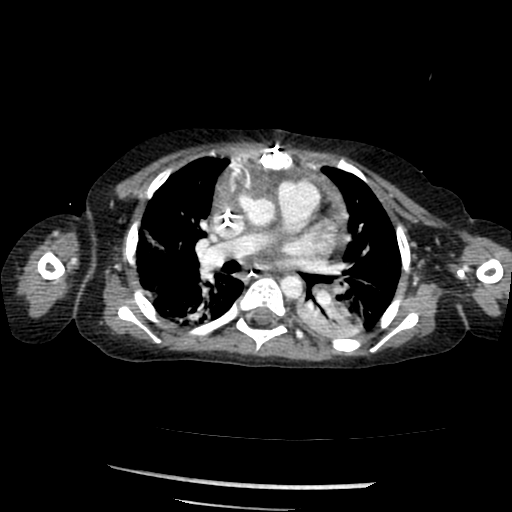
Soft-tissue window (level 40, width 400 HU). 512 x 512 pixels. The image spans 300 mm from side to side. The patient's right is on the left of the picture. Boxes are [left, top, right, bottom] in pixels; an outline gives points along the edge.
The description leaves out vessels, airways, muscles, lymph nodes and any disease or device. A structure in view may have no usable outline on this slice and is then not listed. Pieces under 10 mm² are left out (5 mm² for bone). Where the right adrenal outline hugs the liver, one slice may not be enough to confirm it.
Axial CT image, 6-year-old female, IV and oral contrast given.
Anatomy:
| Label | Position |
|---|---|
| Right lung | outline 201,157 225,158 228,163 215,185 211,210 201,224 205,234 195,246 199,272 204,280 209,281 222,268 229,268 243,284 243,289 218,317 213,318 202,308 182,316 163,316 138,277 136,249 140,223 147,203 169,176 |
| Heart | outline 300,171 320,174 341,197 348,215 348,238 344,249 329,263 312,267 271,267 236,258 216,233 212,216 247,190 278,176 |
| Esophagus | [242, 265, 264, 282] |
| Spinal canal | [253, 307, 273, 324] |
| Left lung | outline 327,166 362,180 387,212 395,231 401,264 399,280 391,301 371,326 354,318 340,299 346,289 343,272 347,267 344,255 350,240 348,213 340,192 323,171 |
| Skeleton | outline 48,252 55,256 64,268 64,272 58,278 55,279 47,279 43,277 38,271 38,262; outline 123,306 127,307 137,320 159,341 156,342 143,328 136,323 122,319 118,315 118,310; outline 134,224 136,224 137,241 132,255 133,262 131,263 126,257 125,249 129,231; outline 137,291 139,291 153,307 156,321 148,318 136,303 134,295; [147, 171, 169, 197]; outline 234,304 237,309 234,317 227,322 214,328 203,336 194,334 194,329 220,318 228,312; outline 241,318 246,325 253,330 272,330 279,326 283,326 286,329 286,331 266,340 257,349 256,341 237,327 236,324; outline 264,278 269,278 274,281 281,292 282,305 284,309 282,315 278,315 265,305 258,305 250,309 243,309 240,306 240,302 251,286 258,280; outline 279,153 289,156 291,159 291,163 279,169 268,167 266,156 268,154; outline 335,339 352,339 357,341 359,345 349,352 341,351 337,350 334,347 333,341; outline 341,160 357,169 365,179 361,178 351,171 339,167 338,164; outline 411,313 416,314 418,317 418,320 413,326 396,332 374,351 370,350 395,329; [381, 300, 399, 327]; outline 399,227 401,228 405,236 409,248 410,259 407,269 405,269 403,266 400,248 398,244 397,230; outline 491,259 496,259 499,262 503,272 502,276 497,281 493,283 486,283 478,278 476,272 482,264 |
| Outer skin contour | outline 180,128 275,128 315,137 362,142 400,156 432,182 452,192 472,214 510,230 510,302 497,332 490,337 466,337 434,355 357,369 247,367 202,360 127,361 105,353 71,328 41,343 29,343 18,337 1,299 1,263 14,245 35,224 51,216 76,212 86,201 94,183 131,148 155,134 |